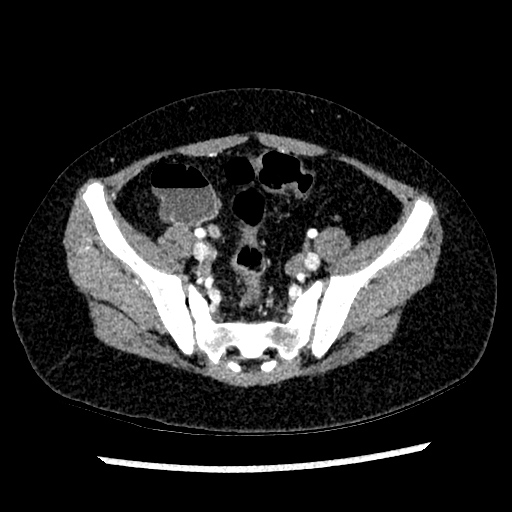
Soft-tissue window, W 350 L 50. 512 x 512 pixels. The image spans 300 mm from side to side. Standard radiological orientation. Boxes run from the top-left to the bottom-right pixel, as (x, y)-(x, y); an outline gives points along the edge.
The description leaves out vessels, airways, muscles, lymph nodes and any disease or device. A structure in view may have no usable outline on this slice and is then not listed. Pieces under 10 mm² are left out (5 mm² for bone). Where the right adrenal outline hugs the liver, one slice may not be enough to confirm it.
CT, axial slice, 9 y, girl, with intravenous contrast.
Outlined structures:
Large bowel at outline (158, 160) (183, 162) (200, 170) (209, 180) (217, 197) (218, 211) (215, 216) (194, 226) (162, 221) (158, 213) (160, 200) (150, 184) (150, 173); outline (268, 150) (279, 150) (292, 154) (313, 172) (315, 178) (308, 193) (299, 197) (286, 193) (271, 192) (257, 181) (245, 185) (232, 185) (227, 181) (223, 168) (228, 159) (240, 155) (254, 156); outline (249, 187) (259, 190) (265, 200) (265, 216) (263, 224) (256, 234) (256, 242) (265, 256) (266, 266) (261, 278) (258, 300) (251, 307) (242, 308) (240, 305) (245, 283) (233, 269) (231, 261) (242, 241) (243, 230) (232, 211) (231, 203) (238, 191). The gonads are at (202, 257)-(211, 275); (284, 254)-(305, 276). Bone: outline (93, 183) (102, 186) (111, 216) (134, 252) (154, 269) (180, 279) (184, 303) (193, 326) (196, 321) (190, 308) (190, 285) (205, 300) (210, 318) (216, 324) (274, 322) (285, 325) (292, 316) (291, 308) (299, 295) (319, 281) (322, 289) (308, 340) (290, 359) (282, 357) (274, 346) (267, 346) (257, 357) (245, 357) (236, 345) (226, 345) (214, 363) (198, 345) (194, 330) (193, 349) (191, 353) (185, 353) (165, 327) (143, 280) (99, 236) (82, 197); (228, 362)-(239, 371); (261, 361)-(276, 371); outline (418, 200) (426, 202) (432, 209) (421, 237) (411, 249) (396, 256) (380, 268) (358, 290) (337, 336) (329, 347) (317, 356) (312, 351) (311, 345) (318, 312) (330, 278) (357, 273) (378, 258) (401, 231). Body surface (skin) at outline (231, 88) (291, 90) (340, 104) (414, 150) (461, 195) (487, 239) (497, 282) (495, 316) (487, 345) (478, 362) (461, 380) (426, 401) (373, 421) (311, 433) (246, 435) (172, 427) (103, 411) (59, 395) (38, 375) (14, 326) (14, 267) (24, 231) (55, 180) (86, 151) (141, 116) (182, 98).